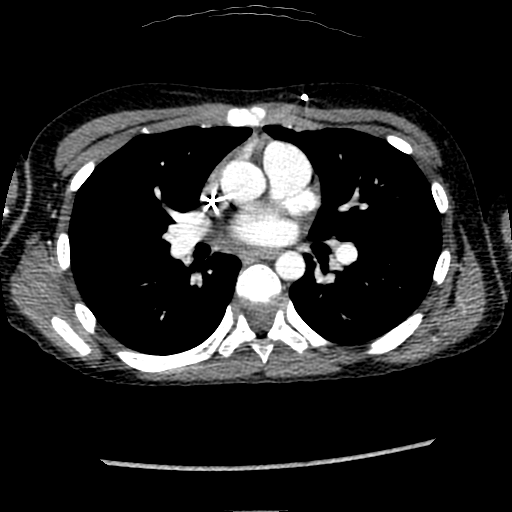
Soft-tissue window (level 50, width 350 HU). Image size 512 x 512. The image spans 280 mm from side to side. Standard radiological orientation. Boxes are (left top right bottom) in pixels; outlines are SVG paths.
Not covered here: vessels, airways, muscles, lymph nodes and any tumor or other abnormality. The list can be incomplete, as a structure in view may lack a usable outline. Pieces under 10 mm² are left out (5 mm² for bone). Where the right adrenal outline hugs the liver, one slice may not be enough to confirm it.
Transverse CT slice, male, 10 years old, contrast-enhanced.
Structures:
Spinal canal: (246 306 274 332). The right lung is at outline M186 127L247 128L250 133L212 168L194 207L183 212L170 207L167 209L172 220L161 237L169 245V255L191 271L189 284L198 289L202 285L203 274L200 269L192 268L198 244L206 245L210 256L215 253L234 256L240 266L223 315L205 339L179 352L148 353L129 347L115 337L85 301L72 269L70 221L79 189L103 161L137 136Z with a hole M155 185L161 192L160 199L153 193Z. The left lung is at outline M268 126L298 133L323 129L361 132L381 139L407 155L425 178L439 215V254L422 299L407 316L385 332L360 342H336L313 329L294 306L290 288L305 273L308 256L315 282L325 290L337 273L359 262V251L351 240L328 237L322 241L329 250L326 270L322 268L310 237L323 203L320 176L297 145L273 137L266 130Z with a hole M355 190L363 201L368 202V208L363 211L353 208L343 214L338 212L337 207L347 201Z. Esophagus: (245 253 271 263). Skeleton at outline M54 317H57L65 322L87 345L89 351L86 354L80 353L56 331L51 321Z; (57 234 69 267); (71 164 92 189); (75 304 94 331); outline M289 302L298 316L319 337L320 344L314 345L309 341L300 352L280 337L271 345L264 362L254 346L244 340H240L227 355L220 353L222 344L220 342L205 359L158 372L135 368L124 361L120 354L130 352L168 356L189 351L212 335L220 325L228 307L232 313V323L222 338L223 342L233 335L241 315L257 341L265 343L279 311L285 323L301 335L288 320Z; (233 108 263 124); (237 264 279 299); outline M415 315H418L420 317V321L416 328L404 340L387 351L380 352L376 350V345L387 334Z; (388 136 411 153); (432 183 447 211); (434 252 449 282). The outer skin contour is at outline M145 82L232 89L351 82L386 88L420 104L444 125L460 147L480 196L487 202L502 204L510 213V299L498 327L485 341L463 353L416 367L370 377L293 383L126 385L85 375L44 351L13 325L1 299V210L14 172L40 131L59 114L99 92Z.